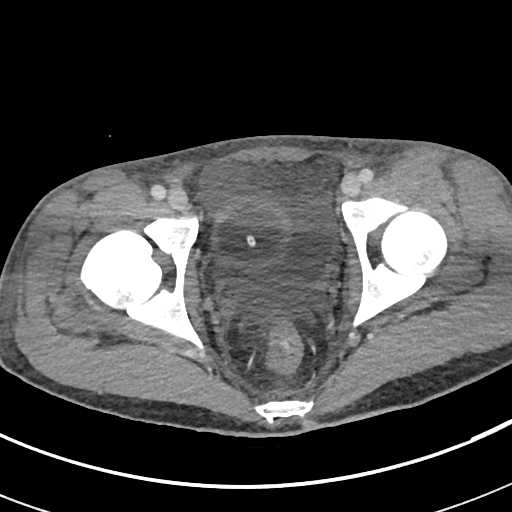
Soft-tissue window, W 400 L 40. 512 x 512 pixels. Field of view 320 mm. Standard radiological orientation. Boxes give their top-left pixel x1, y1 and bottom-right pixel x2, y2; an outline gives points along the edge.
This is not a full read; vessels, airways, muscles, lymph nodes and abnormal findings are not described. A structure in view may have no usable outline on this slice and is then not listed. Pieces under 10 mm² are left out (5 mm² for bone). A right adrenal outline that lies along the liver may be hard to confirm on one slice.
Axial CT, 16 y, boy, contrast given.
Outlined structures:
Bladder at outline [238, 195, 254, 195, 269, 200, 282, 209, 289, 221, 290, 236, 285, 252, 270, 266, 240, 270, 226, 267, 212, 259, 212, 229, 218, 210, 224, 201]. The rectum is at x1=264 y1=316 x2=303 y2=375. Head of the right femur: outline [121, 231, 136, 234, 149, 244, 150, 257, 159, 267, 160, 279, 154, 291, 144, 301, 130, 307, 116, 308, 101, 300, 85, 285, 81, 272, 93, 247, 106, 236]. Head of the left femur: outline [408, 212, 417, 212, 433, 219, 440, 227, 445, 240, 445, 251, 438, 264, 430, 271, 414, 276, 395, 269, 386, 259, 383, 251, 384, 236, 389, 225, 395, 218]. The remaining bones are at outline [193, 217, 197, 219, 198, 229, 187, 257, 183, 297, 187, 317, 201, 343, 201, 348, 188, 339, 130, 317, 126, 310, 151, 299, 162, 290, 172, 293, 176, 285, 176, 264, 172, 254, 162, 250, 144, 231, 144, 228, 158, 218]; outline [295, 400, 307, 403, 311, 402, 312, 406, 308, 411, 301, 416, 298, 414, 288, 416, 274, 416, 271, 422, 269, 422, 264, 416, 256, 410, 257, 406, 269, 402, 283, 402]; outline [373, 197, 403, 205, 407, 209, 404, 213, 397, 212, 391, 215, 366, 234, 365, 251, 371, 268, 374, 270, 378, 265, 383, 264, 392, 272, 412, 277, 423, 275, 425, 280, 412, 294, 354, 325, 361, 300, 363, 276, 354, 237, 344, 219, 342, 204]. The body surface (skin) is at outline [273, 134, 435, 142, 475, 154, 510, 179, 510, 367, 418, 407, 293, 437, 267, 439, 217, 435, 101, 413, 55, 397, 1, 369, 1, 263, 28, 215, 50, 191, 80, 174, 103, 166, 222, 140].